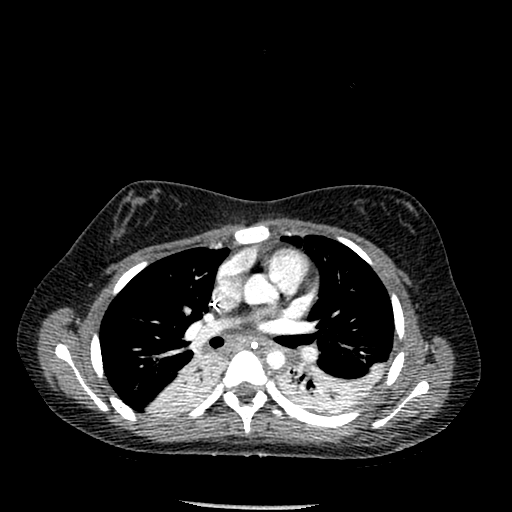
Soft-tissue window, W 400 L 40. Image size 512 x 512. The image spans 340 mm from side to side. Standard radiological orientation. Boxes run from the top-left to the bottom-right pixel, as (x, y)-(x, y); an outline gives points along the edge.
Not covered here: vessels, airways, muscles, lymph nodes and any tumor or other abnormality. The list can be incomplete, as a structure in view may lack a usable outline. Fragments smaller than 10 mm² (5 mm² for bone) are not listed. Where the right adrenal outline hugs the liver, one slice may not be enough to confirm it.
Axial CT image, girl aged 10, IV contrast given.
Outlined structures:
| Structure | Location |
|---|---|
| Right breast | outline (147, 180) (178, 183) (228, 196) (233, 200) (234, 212) (225, 223) (215, 228) (148, 245) (87, 276) (72, 274) (67, 264) (68, 256) (80, 235) (120, 190); area 38.7 cm² |
| Right lung | outline (192, 248) (224, 248) (228, 252) (215, 272) (206, 311) (183, 333) (181, 338) (186, 344) (150, 356) (157, 363) (162, 358) (189, 350) (190, 359) (141, 410) (137, 410) (120, 397) (104, 370) (100, 345) (102, 319) (110, 303) (136, 275) (162, 258) with a hole (184, 305) (192, 309) (188, 316) (181, 311); (211, 337)-(222, 347); area 52.0 cm² |
| Heart | outline (263, 242) (281, 242) (304, 252) (317, 270) (318, 293) (312, 308) (298, 321) (273, 331) (242, 331) (225, 324) (216, 313) (212, 300) (214, 283) (221, 264) (231, 253); area 34.5 cm² |
| Vertebral canal | (235, 383)-(255, 400) |
| Esophagus | (246, 337)-(263, 351) |
| Left lung | outline (309, 236) (323, 236) (346, 246) (370, 267) (387, 292) (393, 316) (391, 348) (384, 360) (375, 361) (357, 377) (340, 377) (325, 371) (318, 364) (322, 352) (315, 339) (294, 347) (277, 341) (280, 336) (313, 334) (319, 329) (320, 320) (309, 318) (319, 299) (321, 281) (320, 270) (305, 248) with a hole (339, 342) (353, 345) (354, 349) (343, 348) with a hole (361, 349) (369, 354) (365, 363) (357, 357); area 39.0 cm² |
| Left breast | outline (346, 185) (392, 187) (411, 194) (419, 201) (433, 220) (443, 243) (447, 273) (440, 284) (429, 288) (417, 285) (385, 251) (364, 237) (341, 227) (308, 221) (294, 213) (293, 201) (299, 194); area 36.9 cm² |
| Bone | outline (58, 344) (62, 344) (67, 348) (73, 366) (79, 373) (85, 385) (107, 407) (105, 410) (101, 409) (84, 389) (77, 378) (72, 366) (56, 355) (55, 349); (90, 336)-(102, 376); outline (111, 398) (116, 398) (126, 405) (132, 411) (134, 418) (132, 420) (129, 420) (123, 417) (112, 405); outline (143, 262) (145, 263) (144, 267) (136, 273) (118, 291) (115, 292) (114, 287) (118, 280) (129, 269); outline (243, 350) (250, 352) (258, 360) (265, 378) (264, 382) (253, 384) (248, 381) (241, 381) (238, 384) (230, 387) (224, 385) (219, 396) (203, 409) (202, 413) (199, 415) (193, 415) (192, 412) (208, 399) (208, 395) (210, 393) (209, 390) (224, 382) (226, 371) (229, 365) (228, 363) (236, 354); outline (228, 391) (231, 392) (237, 398) (238, 405) (240, 407) (251, 407) (253, 405) (252, 400) (259, 391) (263, 392) (266, 396) (266, 399) (263, 404) (253, 413) (249, 424) (250, 429) (247, 432) (244, 429) (244, 423) (240, 415) (226, 403) (223, 395); (235, 226)-(268, 243); outline (270, 383) (273, 384) (284, 398) (298, 408) (310, 414) (316, 416) (334, 416) (352, 412) (355, 414) (355, 416) (343, 425) (335, 427) (314, 426) (300, 421) (287, 413) (274, 399) (268, 389); outline (339, 238) (345, 238) (358, 246) (368, 256) (370, 262) (361, 257) (349, 246) (343, 243); outline (422, 381) (426, 382) (428, 385) (427, 391) (425, 393) (410, 398) (383, 425) (377, 427) (373, 425) (375, 422) (389, 416) (398, 408) (415, 387); outline (399, 356) (401, 356) (402, 358) (402, 367) (397, 377) (390, 384) (388, 382) (390, 370) (394, 361); (392, 296)-(404, 337) |
| Body surface (skin) | outline (141, 180) (187, 184) (247, 200) (273, 200) (349, 184) (382, 185) (408, 193) (427, 211) (439, 232) (453, 280) (473, 328) (480, 372) (469, 396) (452, 419) (431, 437) (402, 451) (372, 459) (140, 453) (114, 447) (70, 425) (46, 402) (24, 363) (17, 341) (20, 319) (38, 284) (98, 212) (122, 188) |